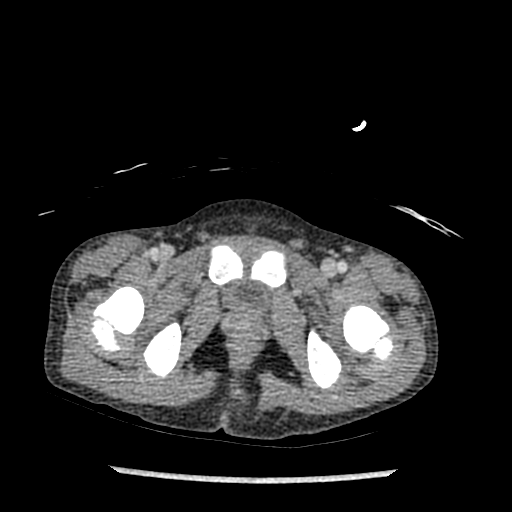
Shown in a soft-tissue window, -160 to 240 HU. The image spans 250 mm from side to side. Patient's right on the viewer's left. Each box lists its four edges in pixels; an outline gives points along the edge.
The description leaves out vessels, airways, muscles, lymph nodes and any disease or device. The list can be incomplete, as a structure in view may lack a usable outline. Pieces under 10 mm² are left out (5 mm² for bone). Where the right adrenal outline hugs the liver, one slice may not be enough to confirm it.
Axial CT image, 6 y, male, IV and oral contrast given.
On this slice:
Right proximal femur: left=91, top=287, right=143, bottom=350
Prostate: left=223, top=313, right=263, bottom=336
Urinary bladder: left=227, top=279, right=265, bottom=308
Rectum: left=228, top=342, right=259, bottom=368
Left proximal femur: left=343, top=306, right=392, bottom=359
Other bones: left=144, top=323, right=181, bottom=376; left=209, top=245, right=242, bottom=284; left=251, top=251, right=285, bottom=287; left=307, top=332, right=341, bottom=388
Outer skin contour: outline (236, 198) (275, 204) (317, 226) (378, 248) (400, 260) (423, 285) (437, 324) (437, 363) (427, 384) (402, 403) (354, 423) (322, 433) (284, 439) (246, 439) (216, 432) (198, 433) (163, 427) (59, 389) (46, 372) (44, 344) (52, 286) (66, 257) (95, 236) (169, 224) (210, 204)